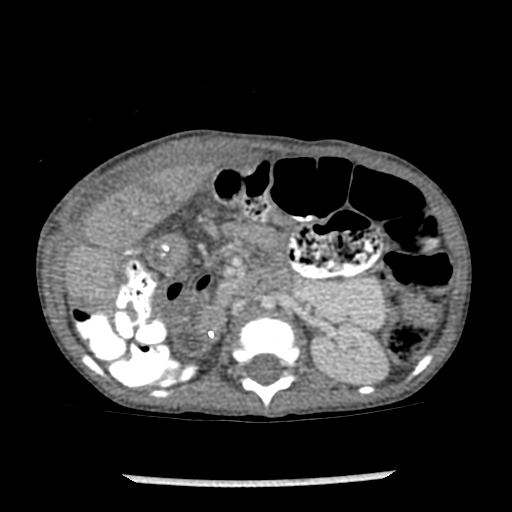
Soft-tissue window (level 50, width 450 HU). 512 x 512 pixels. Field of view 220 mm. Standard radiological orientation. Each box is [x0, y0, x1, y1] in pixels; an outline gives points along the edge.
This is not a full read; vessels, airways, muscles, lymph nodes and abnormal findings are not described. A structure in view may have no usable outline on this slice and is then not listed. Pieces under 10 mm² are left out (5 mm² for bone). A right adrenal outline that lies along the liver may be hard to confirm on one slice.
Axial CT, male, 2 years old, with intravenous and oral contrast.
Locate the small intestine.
Outline 228,221 285,230 283,261 288,270 301,280 368,278 376,282 382,291 384,320 381,328 372,329 347,321 332,323 321,318 309,303 304,304 279,290 276,276 270,269 250,265 241,254 233,253 223,259 211,297 198,311 197,335 210,346 207,354 202,360 178,356 172,347 168,323 163,318 152,316 161,278 142,255 153,237 171,228 185,230 215,247 221,237 220,227.
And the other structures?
- Spinal canal: outline 261,356 269,356 275,358 280,363 281,374 275,381 269,383 259,383 252,378 250,364 255,358
- Liver: outline 190,163 213,163 215,166 190,200 117,250 118,282 114,299 111,302 73,301 64,286 64,262 76,245 88,241 83,229 85,214 130,184 162,170
- Pancreas: [217, 282, 232, 306]
- Duodenum: outline 207,307 218,307 223,311 225,315 224,330 221,337 216,342 207,342 200,335 201,315 202,311; outline 257,271 268,272 273,278 272,285 263,292 252,295 243,295 239,288 239,282 246,276
- Large intestine: outline 132,247 144,249 139,258 158,276 159,284 150,316 166,323 169,334 165,342 170,355 201,366 199,373 183,384 154,389 123,387 92,357 70,320 71,304 110,305 116,301 120,285 120,254; outline 314,152 346,156 408,177 423,191 439,218 454,266 451,300 436,337 408,369 395,367 383,344 382,337 388,322 385,292 374,277 373,267 345,278 302,277 291,269 285,253 288,235 295,223 278,228 249,222 210,199 208,180 222,166 254,164 274,157
- Left kidney: outline 344,325 364,330 383,347 389,365 387,373 379,381 363,384 345,383 320,373 316,368 310,351 312,341 318,336 331,338
- Skeleton: [83, 356, 102, 374]; [153, 390, 167, 396]; outline 261,318 279,320 285,322 290,327 293,333 292,346 298,350 297,357 291,364 274,353 269,352 257,353 242,362 234,356 233,353 235,350 243,348 240,341 242,328 251,321; outline 286,376 293,377 290,384 287,387 276,391 267,404 253,390 247,390 243,386 242,382 246,378 249,378 262,386 268,386 276,382 280,378; [360, 386, 372, 393]; [414, 356, 430, 374]
- Outer skin contour: outline 186,130 225,130 313,143 343,142 361,146 406,162 447,197 467,240 469,303 455,348 418,391 389,405 347,413 317,413 277,419 166,415 120,405 103,395 76,370 56,344 38,295 36,252 44,223 62,197 109,158 150,140